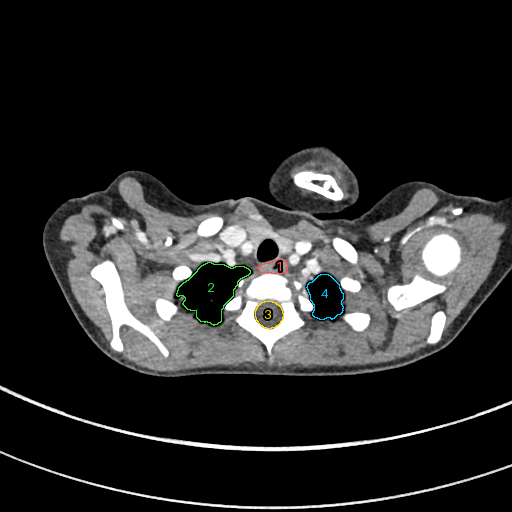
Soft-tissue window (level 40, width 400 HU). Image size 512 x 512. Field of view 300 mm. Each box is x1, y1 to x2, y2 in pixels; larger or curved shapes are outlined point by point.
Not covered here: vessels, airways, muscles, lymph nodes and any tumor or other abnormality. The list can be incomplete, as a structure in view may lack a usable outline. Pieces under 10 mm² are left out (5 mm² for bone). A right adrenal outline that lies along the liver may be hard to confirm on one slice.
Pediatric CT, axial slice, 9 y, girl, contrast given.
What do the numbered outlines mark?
1: esophagus
2: right lung
3: vertebral canal
4: left lung
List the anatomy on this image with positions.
[{"structure": "vertebral canal", "location": ["x1=255 y1=301 x2=283 y2=328"]},
{"structure": "right lung", "location": ["outline [207, 262, 224, 264, 231, 268, 244, 266, 250, 270, 248, 275, 237, 282, 233, 290, 233, 296, 221, 310, 221, 321, 214, 325, 206, 321, 200, 321, 196, 317, 195, 310, 187, 309, 182, 304, 185, 298, 182, 295, 176, 295, 178, 287, 201, 265]"]},
{"structure": "left lung", "location": ["x1=306 y1=274 x2=343 y2=319"]},
{"structure": "esophagus", "location": ["x1=258 y1=259 x2=288 y2=273"]},
{"structure": "bone", "location": ["outline [107, 261, 113, 264, 119, 276, 123, 300, 128, 311, 134, 318, 149, 328, 167, 350, 168, 353, 166, 356, 146, 335, 125, 323, 118, 328, 118, 335, 123, 348, 120, 351, 112, 347, 112, 322, 106, 306, 105, 292, 103, 286, 91, 275, 91, 271, 96, 266]", "x1=156 y1=299 x2=176 y2=320", "x1=173 y1=265 x2=191 y2=280", "x1=198 y1=217 x2=222 y2=236", "x1=226 y1=296 x2=240 y2=310", "outline [264, 274, 274, 274, 285, 278, 285, 286, 291, 294, 288, 300, 293, 304, 295, 311, 303, 322, 298, 328, 278, 338, 269, 351, 260, 339, 242, 327, 237, 321, 248, 301, 257, 303, 253, 311, 253, 316, 262, 327, 273, 329, 283, 319, 284, 313, 280, 300, 273, 298, 258, 299, 256, 297, 250, 297, 246, 292, 252, 281]", "outline [304, 171, 331, 176, 341, 190, 343, 194, 342, 197, 338, 200, 334, 200, 313, 190, 297, 185, 294, 180, 294, 177, 298, 173]", "x1=299 y1=296 x2=312 y2=310", "outline [336, 238, 339, 238, 347, 242, 355, 250, 357, 256, 354, 263, 343, 257, 336, 250, 333, 245, 333, 241]", "x1=341 y1=277 x2=360 y2=292", "x1=345 y1=312 x2=369 y2=330", "outline [416, 276, 434, 284, 443, 286, 444, 289, 439, 293, 432, 295, 415, 305, 397, 310, 388, 299, 389, 289, 393, 286, 408, 285, 413, 281]", "x1=423 y1=234 x2=459 y2=275", "x1=428 y1=311 x2=445 y2=343"]},
{"structure": "body surface (skin)", "location": ["outline [312, 147, 333, 151, 351, 170, 358, 186, 355, 205, 358, 210, 369, 207, 393, 189, 409, 182, 424, 182, 465, 196, 487, 199, 510, 197, 510, 275, 447, 345, 407, 365, 370, 373, 208, 373, 165, 377, 130, 369, 113, 360, 93, 342, 64, 297, 44, 250, 44, 229, 61, 205, 105, 187, 126, 172, 148, 174, 179, 197, 194, 203, 262, 198, 267, 195, 272, 176, 280, 164, 292, 154]"]}]